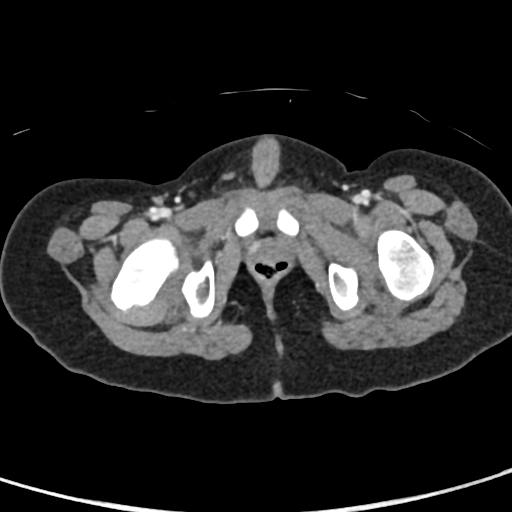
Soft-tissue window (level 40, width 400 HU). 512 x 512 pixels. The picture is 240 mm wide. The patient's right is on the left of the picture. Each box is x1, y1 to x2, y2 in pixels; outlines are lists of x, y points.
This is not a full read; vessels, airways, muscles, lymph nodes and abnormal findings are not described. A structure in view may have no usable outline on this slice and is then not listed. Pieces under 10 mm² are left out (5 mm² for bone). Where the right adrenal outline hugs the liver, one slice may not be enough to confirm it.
Axial CT, 2 y, boy, contrast given.
Anatomy:
Upper right femur: outline [155, 238, 166, 238, 173, 243, 178, 254, 179, 267, 165, 280, 150, 302, 143, 306, 121, 310, 112, 301, 112, 285, 129, 254, 141, 244]
Prostate gland: x1=248 y1=237 x2=292 y2=261
Rectum: x1=250 y1=261 x2=288 y2=282
Upper left femur: outline [387, 230, 399, 230, 411, 236, 433, 262, 433, 272, 428, 287, 422, 293, 407, 301, 398, 299, 390, 292, 379, 268, 378, 237]
Remaining bones: x1=182 y1=263 x2=213 y2=317; x1=236 y1=210 x2=257 y2=235; x1=278 y1=211 x2=297 y2=234; x1=328 y1=264 x2=357 y2=309
Body surface (skin): outline [258, 134, 295, 138, 351, 166, 362, 166, 388, 152, 411, 148, 454, 158, 482, 172, 510, 196, 510, 339, 446, 375, 403, 389, 257, 403, 205, 403, 126, 389, 77, 373, 47, 353, 1, 309, 1, 238, 24, 205, 41, 190, 76, 178, 125, 178, 157, 183, 172, 178, 223, 144]